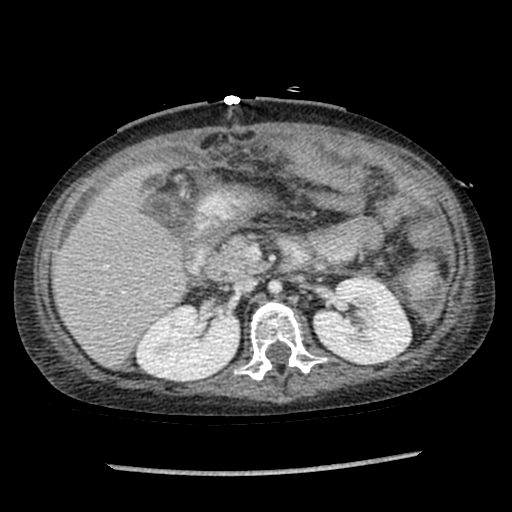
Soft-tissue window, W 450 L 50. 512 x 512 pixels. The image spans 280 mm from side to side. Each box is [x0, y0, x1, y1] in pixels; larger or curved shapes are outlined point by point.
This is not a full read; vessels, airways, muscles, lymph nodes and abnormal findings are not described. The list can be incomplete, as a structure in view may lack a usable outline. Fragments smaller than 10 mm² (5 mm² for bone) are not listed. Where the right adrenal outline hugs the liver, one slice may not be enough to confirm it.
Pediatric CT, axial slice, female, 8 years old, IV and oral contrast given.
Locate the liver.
Outline 170,161 174,163 172,167 143,180 142,185 147,191 140,205 145,215 177,239 186,291 179,301 142,331 127,364 112,370 92,358 62,321 54,296 54,260 79,217 107,183 136,166.
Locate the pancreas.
Outline 237,234 241,235 245,240 248,253 252,258 264,259 268,261 271,266 261,273 244,275 231,284 216,283 205,273 208,261 213,252 221,244.
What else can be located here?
Spinal canal: [265, 341, 290, 363]
Gallbladder: [147, 193, 179, 221]
Spleen: [405, 258, 438, 300]
Stomach: outline 221,183 254,186 271,201 233,227 216,242 195,243 190,240 187,234 187,224 192,206 201,193
Duodenum: [184, 240, 210, 275]
Right kidney: outline 182,305 193,306 203,320 232,314 239,327 237,348 220,370 201,379 178,381 151,375 138,364 138,343 155,322
Left kidney: outline 351,278 366,278 381,283 400,304 409,323 411,340 396,356 373,364 353,363 329,349 318,337 314,327 316,313 329,308 339,284
Bones: outline 269,302 282,304 293,312 293,316 299,324 298,329 304,349 313,356 326,358 325,361 315,363 305,373 297,366 289,364 291,348 284,341 277,339 264,352 271,367 261,379 254,379 247,373 234,372 238,372 251,361 254,353 251,322 257,310
Skin surface: outline 254,97 312,100 345,108 409,138 453,174 479,215 491,253 495,301 491,324 482,343 457,370 424,389 376,403 325,411 266,417 154,415 99,407 65,395 44,377 28,355 14,313 14,275 19,252 42,202 81,156 133,120 184,104